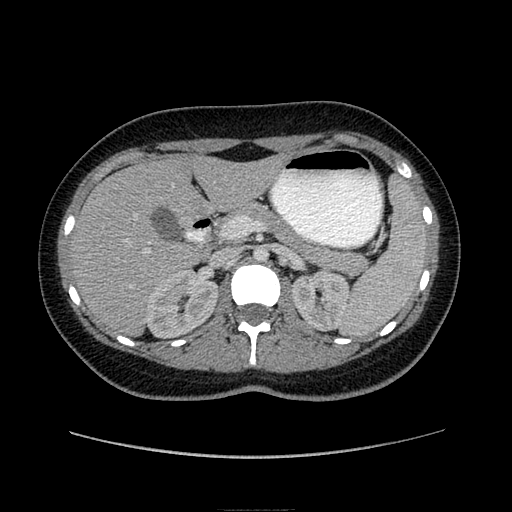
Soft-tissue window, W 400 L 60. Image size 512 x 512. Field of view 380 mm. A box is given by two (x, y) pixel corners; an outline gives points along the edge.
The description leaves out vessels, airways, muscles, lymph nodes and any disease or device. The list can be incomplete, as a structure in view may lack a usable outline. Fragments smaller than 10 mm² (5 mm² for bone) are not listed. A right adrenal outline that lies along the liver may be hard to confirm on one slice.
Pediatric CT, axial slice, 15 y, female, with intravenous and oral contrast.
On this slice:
The liver is at outline (280, 152) (289, 156) (266, 188) (235, 209) (200, 215) (186, 227) (167, 205) (154, 205) (149, 210) (148, 220) (155, 234) (168, 244) (188, 244) (199, 254) (199, 262) (170, 272) (150, 289) (144, 302) (144, 330) (139, 336) (119, 333) (92, 313) (76, 281) (71, 244) (80, 213) (100, 182) (128, 166) (166, 156) (199, 154) (231, 162) (249, 162); area 103.4 cm². The right kidney is at outline (185, 269) (191, 269) (202, 279) (215, 283) (217, 286) (215, 305) (210, 315) (189, 332) (172, 338) (159, 338) (151, 332) (146, 322) (149, 296) (165, 278); area 20.2 cm². Gallbladder at (151, 206)-(183, 241); area 4.5 cm². The duodenum is at (184, 216)-(211, 242); area 2.9 cm². Pancreas: outline (249, 204) (263, 206) (278, 217) (298, 237) (310, 244) (335, 251) (362, 255) (367, 262) (366, 267) (358, 275) (350, 276) (315, 265) (284, 243) (261, 223) (244, 215) (242, 208); area 13.2 cm². The vertebral canal is at (243, 303)-(265, 324). The stomach is at outline (330, 149) (351, 149) (361, 153) (377, 173) (383, 187) (384, 212) (380, 226) (372, 238) (357, 247) (335, 247) (304, 237) (274, 210) (268, 198) (270, 188) (287, 160) (299, 154); area 49.7 cm². Left kidney at outline (313, 273) (337, 274) (344, 278) (347, 283) (348, 293) (343, 313) (335, 329) (321, 330) (311, 326) (303, 319) (296, 308) (292, 286) (298, 278); area 14.3 cm². Spleen: outline (393, 173) (406, 183) (419, 205) (425, 238) (421, 268) (405, 301) (377, 330) (368, 335) (345, 335) (339, 327) (350, 291) (388, 249) (393, 218) (388, 181); area 35.8 cm². Bone: (64, 216)-(74, 233); (69, 286)-(79, 304); (117, 335)-(133, 345); (172, 339)-(185, 346); (231, 264)-(280, 306); outline (243, 321) (252, 326) (256, 326) (262, 322) (265, 322) (269, 324) (270, 327) (267, 331) (259, 331) (257, 333) (255, 342) (255, 363) (253, 364) (250, 362) (251, 339) (246, 332) (238, 329) (239, 325); (335, 338)-(349, 344); (380, 322)-(395, 335); (398, 164)-(410, 177); (419, 270)-(429, 289); (423, 207)-(432, 223). Body surface (skin) at outline (311, 100) (352, 104) (380, 116) (423, 153) (447, 190) (459, 230) (459, 272) (449, 310) (423, 355) (388, 385) (355, 397) (331, 401) (287, 399) (259, 391) (195, 401) (147, 399) (127, 393) (96, 374) (54, 326) (42, 298) (38, 275) (38, 247) (44, 216) (68, 171) (108, 133) (152, 112) (189, 106) (241, 106).